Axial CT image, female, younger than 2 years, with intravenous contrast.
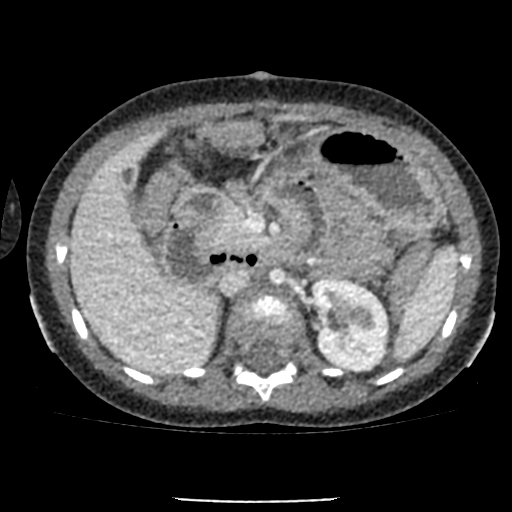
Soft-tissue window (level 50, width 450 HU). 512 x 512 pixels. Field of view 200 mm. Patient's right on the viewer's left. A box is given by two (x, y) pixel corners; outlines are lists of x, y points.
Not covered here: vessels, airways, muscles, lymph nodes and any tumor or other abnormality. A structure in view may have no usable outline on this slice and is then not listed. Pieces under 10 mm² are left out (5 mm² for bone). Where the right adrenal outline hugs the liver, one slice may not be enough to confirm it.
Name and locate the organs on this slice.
| Organ or tissue | Where |
|---|---|
| Liver | outline (159, 128) (166, 130) (138, 161) (124, 163) (118, 168) (117, 182) (125, 194) (135, 228) (155, 264) (170, 278) (213, 295) (220, 307) (217, 334) (205, 360) (193, 369) (174, 373) (143, 371) (124, 362) (107, 348) (80, 309) (69, 267) (74, 218) (89, 182) (107, 159); (269, 112)-(311, 121); area 28.8 cm² |
| Gallbladder | (118, 164)-(137, 190) |
| Large bowel | outline (171, 158) (179, 161) (193, 181) (184, 183) (179, 188) (169, 209) (167, 221) (163, 229) (156, 236) (151, 237) (143, 231) (136, 220) (136, 198) (155, 169); (182, 117)-(266, 153); outline (422, 239) (430, 239) (436, 243) (436, 246) (421, 269) (407, 298) (399, 321) (394, 326) (391, 319) (390, 307) (384, 293) (384, 286) (404, 252) (412, 244); area 10.6 cm² |
| Duodenum | outline (287, 178) (307, 180) (321, 194) (329, 232) (319, 252) (294, 265) (268, 269) (261, 275) (229, 269) (211, 285) (190, 284) (164, 269) (161, 257) (164, 234) (177, 206) (189, 193) (210, 187) (224, 194) (232, 208) (217, 223) (215, 239) (224, 248) (247, 248) (283, 232) (280, 217) (265, 198) (265, 193) (272, 184); area 16.0 cm² |
| Pancreas | (217, 208)-(256, 247); area 1.6 cm² |
| Vertebral canal | (246, 337)-(282, 372) |
| Small bowel | outline (312, 169) (343, 186) (403, 234) (402, 246) (378, 285) (339, 276) (317, 279) (308, 276) (308, 266) (323, 252) (331, 232) (322, 191) (304, 175); area 9.5 cm² |
| Left kidney | outline (328, 278) (348, 280) (365, 288) (385, 311) (388, 321) (387, 346) (382, 358) (370, 369) (351, 371) (337, 367) (318, 347) (321, 322) (312, 287) (318, 281); area 8.5 cm² |
| Stomach | outline (340, 127) (358, 127) (375, 132) (415, 157) (429, 171) (437, 186) (443, 207) (440, 221) (426, 229) (398, 227) (325, 172) (314, 159) (314, 148) (320, 136); area 12.4 cm² |
| Spleen | outline (443, 245) (454, 248) (458, 262) (451, 305) (433, 337) (409, 358) (401, 360) (396, 356) (394, 346) (402, 316) (428, 261); area 6.2 cm² |
| Bone | (56, 246)-(66, 260); (72, 311)-(87, 337); (127, 369)-(150, 383); (188, 368)-(202, 376); outline (290, 364) (295, 369) (291, 379) (286, 383) (274, 387) (266, 398) (263, 398) (251, 386) (240, 383) (236, 377) (236, 370) (238, 368) (246, 372) (251, 372) (262, 378) (266, 378) (282, 370); (254, 299)-(283, 315); (326, 368)-(339, 375); (380, 370)-(400, 382); (442, 313)-(455, 335); (461, 256)-(470, 266) |
| Body surface (skin) | outline (247, 73) (352, 83) (401, 100) (452, 142) (474, 170) (489, 198) (498, 231) (499, 261) (494, 315) (488, 336) (474, 359) (458, 375) (407, 411) (340, 431) (274, 425) (187, 431) (134, 417) (90, 391) (52, 351) (36, 321) (21, 258) (15, 253) (1, 254) (4, 215) (1, 211) (28, 201) (73, 142) (108, 112) (159, 86) |